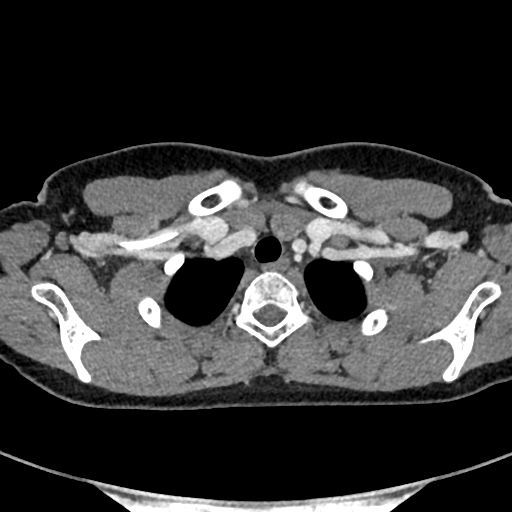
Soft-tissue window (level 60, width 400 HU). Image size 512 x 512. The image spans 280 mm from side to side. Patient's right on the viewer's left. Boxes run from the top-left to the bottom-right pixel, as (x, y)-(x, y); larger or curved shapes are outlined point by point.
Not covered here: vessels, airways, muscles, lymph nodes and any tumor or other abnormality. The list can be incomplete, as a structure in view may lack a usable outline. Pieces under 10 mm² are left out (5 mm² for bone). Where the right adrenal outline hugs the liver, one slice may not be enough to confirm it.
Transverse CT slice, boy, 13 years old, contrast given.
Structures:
Vertebral canal: (257, 305)-(282, 326)
Right lung: outline (229, 258) (238, 260) (243, 269) (225, 306) (212, 319) (195, 325) (176, 316) (168, 308) (166, 297) (170, 285) (185, 264) (196, 260) (221, 262)
Left lung: outline (316, 260) (338, 262) (349, 267) (357, 276) (365, 300) (363, 308) (357, 314) (345, 319) (336, 319) (324, 313) (317, 306) (310, 295) (304, 277) (308, 265)
Esophagus: (261, 254)-(290, 271)
Bone: outline (41, 283) (49, 283) (57, 286) (64, 293) (79, 318) (99, 337) (99, 339) (87, 341) (82, 346) (80, 352) (81, 363) (90, 375) (90, 380) (87, 382) (80, 379) (74, 365) (63, 348) (57, 316) (49, 306) (38, 301) (32, 295) (32, 287); (138, 297)-(160, 327); (164, 253)-(183, 274); outline (228, 180) (234, 182) (239, 187) (240, 193) (238, 198) (213, 213) (195, 215) (190, 212) (189, 203) (198, 194) (210, 188) (218, 186); outline (266, 272) (279, 274) (294, 287) (297, 292) (295, 299) (301, 312) (307, 317) (304, 323) (273, 346) (269, 346) (236, 323) (236, 318) (241, 313) (246, 290) (257, 277) with a hole (272, 302) (288, 313) (277, 325) (266, 327) (259, 323) (251, 313) (264, 304); (303, 186)-(346, 217); (354, 261)-(372, 280); (362, 309)-(386, 335); outline (485, 282) (496, 284) (499, 287) (500, 293) (495, 299) (486, 304) (478, 314) (474, 326) (474, 338) (471, 350) (457, 376) (447, 381) (444, 379) (443, 374) (454, 358) (451, 344) (441, 338) (423, 342) (422, 340) (446, 327) (460, 312) (474, 289)
Body surface (skin): outline (152, 142) (193, 142) (249, 154) (282, 154) (338, 142) (375, 142) (412, 150) (478, 176) (511, 201) (510, 382) (462, 399) (422, 405) (229, 406) (150, 411) (140, 408) (99, 409) (70, 403) (51, 395) (1, 363) (1, 207) (30, 198) (57, 170) (69, 164)